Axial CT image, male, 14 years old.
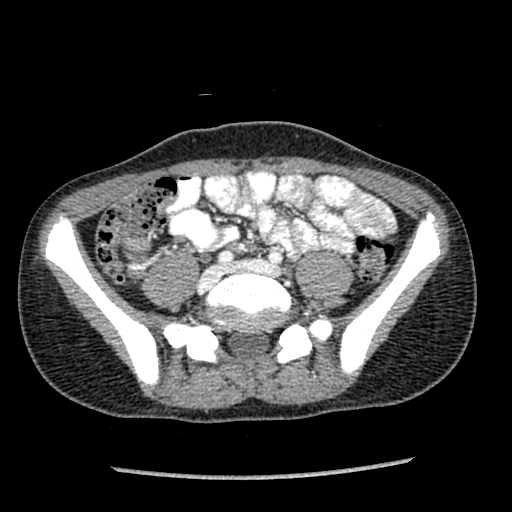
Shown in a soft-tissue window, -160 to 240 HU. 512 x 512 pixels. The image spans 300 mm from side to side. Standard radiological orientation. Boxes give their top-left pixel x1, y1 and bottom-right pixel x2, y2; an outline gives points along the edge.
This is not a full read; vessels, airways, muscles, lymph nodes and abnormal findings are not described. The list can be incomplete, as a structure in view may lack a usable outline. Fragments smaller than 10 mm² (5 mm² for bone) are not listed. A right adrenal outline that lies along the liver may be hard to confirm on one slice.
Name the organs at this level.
Small bowel and large bowel.
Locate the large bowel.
Outline [162, 175, 174, 176, 178, 187, 177, 195, 164, 209, 169, 217, 167, 229, 160, 233, 133, 230, 121, 238, 117, 252, 127, 279, 123, 285, 116, 284, 96, 261, 94, 242, 98, 220, 114, 202]; outline [358, 234, 368, 236, 376, 240, 392, 242, 395, 245, 395, 257, 377, 281, 367, 281, 359, 271, 359, 261, 355, 249, 355, 236].
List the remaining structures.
- Small bowel: outline [133, 233, 143, 233, 155, 236, 155, 240, 150, 246, 150, 251, 145, 260, 126, 259, 120, 253, 120, 245, 122, 241, 127, 236]; outline [247, 169, 265, 170, 278, 178, 285, 174, 302, 174, 312, 180, 321, 175, 345, 178, 392, 210, 397, 224, 395, 235, 392, 240, 382, 239, 359, 231, 353, 235, 350, 258, 332, 250, 312, 250, 292, 261, 282, 248, 260, 239, 252, 219, 223, 212, 203, 195, 197, 208, 211, 219, 217, 229, 235, 224, 239, 238, 200, 253, 183, 235, 169, 233, 173, 217, 168, 208, 179, 195, 179, 175, 190, 174, 204, 179, 219, 174, 240, 175]
- Bone: outline [60, 217, 71, 224, 78, 251, 98, 287, 126, 315, 143, 325, 153, 338, 158, 370, 157, 379, 153, 383, 146, 383, 138, 376, 121, 336, 95, 302, 71, 277, 46, 257, 48, 236, 53, 226, 60, 221]; outline [172, 323, 182, 324, 188, 327, 195, 327, 199, 325, 209, 328, 217, 338, 218, 342, 217, 347, 213, 351, 215, 356, 214, 360, 207, 361, 194, 359, 188, 354, 187, 345, 185, 343, 179, 347, 174, 347, 164, 334, 164, 329, 166, 326]; outline [239, 273, 265, 276, 275, 280, 289, 295, 289, 307, 284, 311, 279, 306, 269, 306, 250, 313, 231, 304, 224, 305, 219, 302, 216, 305, 210, 304, 208, 297, 216, 292, 217, 285, 223, 280, 233, 279]; outline [292, 325, 298, 325, 306, 331, 307, 336, 311, 342, 311, 348, 309, 350, 309, 353, 282, 363, 278, 360, 277, 356, 282, 349, 282, 346, 279, 343, 280, 336, 286, 329]; outline [317, 320, 326, 320, 331, 326, 331, 331, 325, 339, 319, 339, 312, 333, 310, 329, 312, 324]; outline [429, 213, 434, 217, 432, 223, 437, 235, 439, 254, 412, 278, 395, 299, 375, 329, 362, 363, 351, 372, 345, 371, 341, 364, 340, 352, 346, 328, 381, 295, 393, 280, 411, 249, 420, 224, 426, 220]
- Body surface (skin): outline [257, 120, 293, 122, 327, 132, 421, 174, 451, 200, 469, 238, 477, 290, 471, 336, 456, 365, 436, 385, 401, 403, 289, 420, 198, 424, 120, 418, 99, 413, 60, 394, 34, 365, 22, 336, 18, 315, 20, 254, 26, 230, 36, 210, 66, 182, 120, 162, 174, 134]